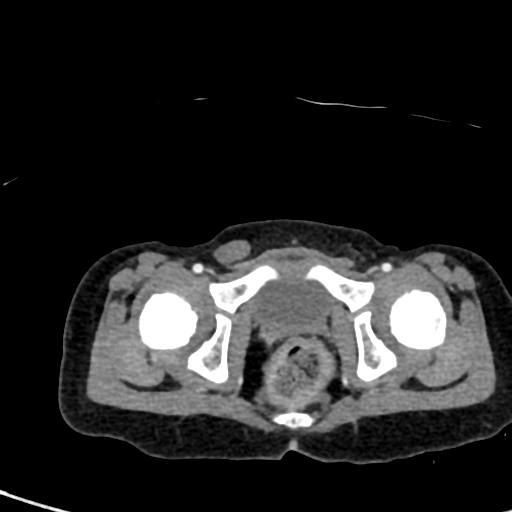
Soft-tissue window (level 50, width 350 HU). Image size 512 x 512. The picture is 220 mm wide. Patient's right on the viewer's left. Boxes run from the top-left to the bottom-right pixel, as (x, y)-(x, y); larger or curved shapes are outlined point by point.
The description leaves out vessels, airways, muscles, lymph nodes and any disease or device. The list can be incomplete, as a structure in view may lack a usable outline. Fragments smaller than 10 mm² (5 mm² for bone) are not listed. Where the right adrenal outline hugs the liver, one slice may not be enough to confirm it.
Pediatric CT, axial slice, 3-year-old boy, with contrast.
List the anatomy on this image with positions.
- Urinary bladder: outline (275, 280) (315, 282) (329, 294) (331, 305) (322, 318) (312, 325) (293, 328) (266, 325) (257, 318) (253, 308) (253, 300) (265, 285); 5.8 cm²
- Rectum: outline (293, 336) (320, 341) (332, 354) (335, 360) (335, 371) (328, 384) (314, 399) (298, 409) (287, 410) (275, 404) (267, 396) (264, 374) (271, 355); 7.3 cm²
- Gonad (testis): (213, 240)-(250, 264); 1.3 cm²
- Right femoral head: outline (168, 292) (180, 293) (189, 300) (189, 305) (196, 318) (196, 324) (184, 345) (176, 348) (156, 349) (142, 341) (139, 333) (139, 320) (144, 305) (154, 294) (166, 294); 5.0 cm²
- Left femoral head: outline (412, 290) (421, 290) (433, 295) (438, 300) (445, 316) (444, 336) (433, 347) (416, 348) (405, 345) (398, 340) (390, 329) (389, 314) (393, 304) (399, 297); 5.0 cm²
- Other bones: outline (218, 315) (225, 316) (230, 322) (226, 354) (227, 376) (221, 382) (215, 382) (208, 379) (190, 368) (188, 365) (188, 360) (191, 355) (215, 333); outline (263, 266) (267, 266) (272, 269) (274, 275) (266, 280) (248, 299) (242, 302) (231, 312) (222, 309) (216, 304) (210, 291) (210, 287) (213, 284) (224, 284) (237, 280); (277, 413)-(310, 425); outline (317, 266) (323, 266) (334, 273) (353, 281) (370, 283) (373, 287) (373, 290) (368, 301) (356, 310) (351, 309) (345, 302) (333, 295) (319, 280) (310, 276) (310, 271); outline (363, 312) (367, 312) (369, 314) (369, 325) (374, 335) (395, 358) (395, 364) (393, 367) (370, 380) (365, 380) (358, 374) (358, 343) (354, 321) (356, 317)
- Skin surface: outline (268, 219) (301, 219) (346, 226) (397, 246) (456, 246) (484, 259) (510, 286) (510, 428) (462, 447) (371, 465) (327, 463) (299, 455) (249, 461) (167, 460) (72, 428) (59, 405) (59, 368) (68, 308) (88, 269) (106, 254) (131, 244) (194, 244) (230, 226)